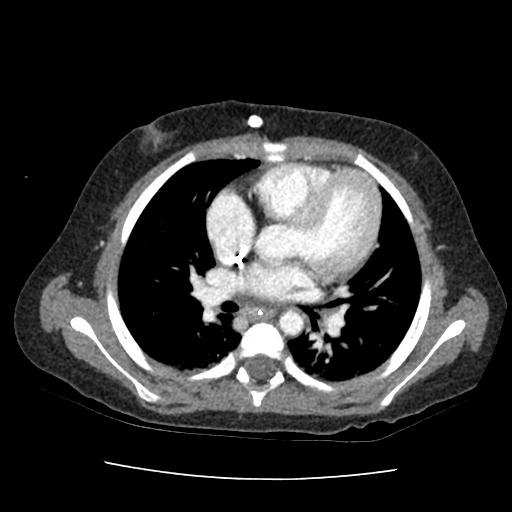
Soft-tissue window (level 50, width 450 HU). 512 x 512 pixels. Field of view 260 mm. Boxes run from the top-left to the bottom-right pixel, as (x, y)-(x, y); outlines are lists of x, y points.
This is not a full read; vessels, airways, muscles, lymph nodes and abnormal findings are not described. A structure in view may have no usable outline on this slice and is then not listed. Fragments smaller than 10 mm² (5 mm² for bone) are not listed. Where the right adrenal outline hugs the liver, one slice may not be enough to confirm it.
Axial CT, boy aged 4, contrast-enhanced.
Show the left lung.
At (316, 361)-(325, 370); outline (385, 194) (401, 213) (415, 247) (419, 263) (417, 304) (401, 338) (382, 361) (362, 365) (355, 360) (350, 374) (336, 379) (324, 373) (334, 357) (336, 345) (344, 350) (351, 348) (343, 339) (346, 337) (343, 329) (347, 324) (347, 314) (353, 309) (375, 312) (380, 303) (357, 305) (356, 302) (377, 289) (394, 269) (392, 265) (364, 291) (351, 289) (351, 280) (382, 244) (380, 229) with a hole (375, 295) (386, 295) (398, 304) (389, 304) (375, 298) with a hole (359, 334) (365, 346) (361, 350) (357, 348) (356, 337).
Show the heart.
Outline (279, 160) (353, 167) (366, 174) (379, 191) (379, 225) (369, 255) (350, 276) (315, 301) (277, 303) (231, 296) (218, 291) (212, 284) (217, 263) (206, 224) (213, 200) (238, 178).
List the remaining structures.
- Spinal canal: (250, 358)-(271, 378)
- Right lung: outline (212, 160) (254, 160) (256, 165) (233, 177) (209, 200) (209, 189) (203, 197) (205, 237) (214, 262) (199, 272) (192, 258) (187, 258) (190, 288) (184, 294) (199, 303) (201, 322) (207, 330) (217, 327) (223, 334) (229, 329) (239, 339) (234, 347) (216, 353) (207, 361) (187, 357) (158, 359) (136, 340) (122, 314) (118, 293) (122, 257) (138, 219) (158, 191) (187, 166)
- Esophagus: (246, 305)-(278, 322)
- Bones: outline (75, 317) (83, 318) (90, 325) (102, 347) (124, 371) (148, 391) (158, 397) (155, 400) (148, 400) (140, 396) (134, 383) (106, 357) (98, 345) (89, 336) (72, 327) (70, 321); outline (109, 293) (111, 293) (115, 301) (117, 310) (124, 325) (141, 351) (150, 369) (146, 369) (138, 364) (127, 353) (120, 343) (112, 327) (108, 313) (107, 300); outline (190, 153) (193, 155) (194, 159) (177, 169) (157, 189) (138, 215) (125, 241) (122, 242) (121, 234) (124, 222) (129, 211) (141, 194) (157, 177) (169, 167); outline (230, 354) (233, 356) (234, 364) (229, 372) (217, 377) (191, 379) (193, 376) (215, 367); (236, 367)-(248, 383); (240, 323)-(283, 358); (251, 391)-(266, 405); (264, 143)-(285, 160); (270, 372)-(283, 388); outline (288, 357) (295, 366) (303, 373) (329, 386) (331, 389) (328, 391) (319, 389) (315, 386) (308, 384) (307, 385) (298, 380) (286, 368) (285, 361); outline (359, 154) (382, 173) (400, 193) (408, 207) (411, 215) (411, 221) (408, 220) (391, 194) (368, 171) (355, 162); outline (457, 320) (462, 320) (465, 323) (463, 329) (457, 335) (441, 343) (422, 366) (399, 388) (390, 401) (387, 404) (382, 405) (381, 403) (383, 399) (423, 361) (448, 326); outline (426, 283) (429, 285) (430, 290) (430, 304) (427, 319) (422, 332) (412, 350) (405, 359) (393, 371) (383, 376) (382, 374) (389, 365) (393, 354) (405, 337) (414, 319)
- Skin surface: outline (221, 101) (291, 106) (381, 120) (415, 135) (437, 156) (461, 196) (505, 299) (501, 325) (489, 358) (468, 390) (396, 422) (331, 435) (191, 429) (148, 423) (113, 411) (84, 397) (27, 357) (15, 332) (18, 297) (28, 277) (64, 227) (101, 159) (120, 139) (143, 124) (175, 110)